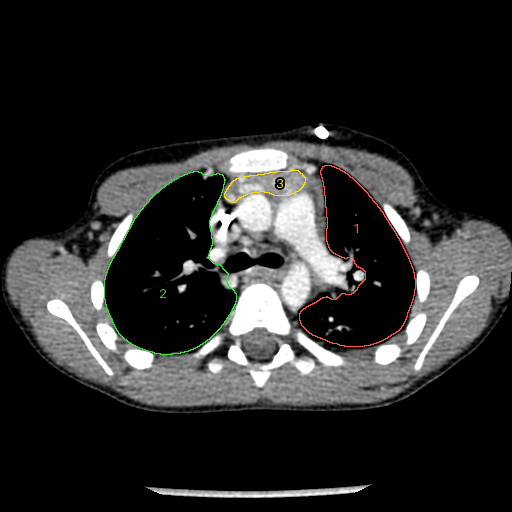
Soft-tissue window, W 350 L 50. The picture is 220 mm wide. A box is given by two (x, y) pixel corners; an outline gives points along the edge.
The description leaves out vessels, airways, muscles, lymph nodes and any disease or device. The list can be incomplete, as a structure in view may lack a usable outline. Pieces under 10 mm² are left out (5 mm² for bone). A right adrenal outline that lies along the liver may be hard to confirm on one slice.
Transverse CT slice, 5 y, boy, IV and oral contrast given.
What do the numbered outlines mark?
1: left lung
2: right lung
3: thymus
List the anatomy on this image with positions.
| Organ or tissue | Where |
|---|---|
| Right lung | outline (193, 171) (205, 175) (219, 173) (225, 179) (209, 221) (212, 245) (208, 255) (228, 273) (226, 281) (236, 293) (236, 301) (221, 327) (199, 346) (180, 353) (154, 353) (131, 344) (118, 333) (106, 308) (104, 279) (112, 258) (143, 206) (166, 184) |
| Thymus | outline (290, 170) (298, 170) (305, 177) (303, 186) (294, 193) (289, 195) (273, 195) (263, 191) (252, 192) (242, 196) (235, 202) (229, 201) (224, 197) (226, 189) (236, 178) |
| Vertebral canal | outline (256, 331) (267, 332) (271, 335) (273, 339) (275, 346) (274, 351) (272, 355) (266, 359) (253, 359) (248, 355) (246, 351) (246, 340) (251, 334) |
| Esophagus | (262, 268)-(284, 280) |
| Left lung | outline (324, 165) (344, 171) (368, 193) (395, 231) (413, 268) (414, 295) (403, 325) (387, 338) (370, 345) (344, 346) (329, 342) (309, 333) (299, 320) (299, 313) (306, 306) (322, 297) (335, 299) (341, 293) (350, 294) (365, 278) (365, 272) (351, 257) (341, 257) (328, 247) (325, 196) (320, 174) |
| Bone | outline (54, 299) (60, 300) (67, 306) (75, 322) (85, 334) (100, 357) (111, 370) (111, 374) (106, 372) (89, 350) (85, 342) (74, 327) (65, 319) (54, 315) (49, 311) (47, 308) (47, 304) (48, 302); (91, 281)-(103, 309); (97, 323)-(116, 349); (108, 215)-(131, 255); (125, 349)-(152, 369); (200, 337)-(218, 354); (208, 360)-(220, 371); (228, 345)-(247, 364); outline (264, 149) (272, 149) (283, 152) (286, 155) (285, 166) (278, 169) (263, 171) (240, 172) (232, 171) (230, 169) (232, 166) (230, 160) (236, 155) (253, 150); outline (254, 284) (264, 284) (275, 292) (289, 325) (287, 333) (283, 334) (269, 331) (264, 326) (256, 326) (244, 333) (236, 335) (230, 331) (240, 297) (248, 287); outline (284, 344) (287, 344) (289, 346) (293, 354) (293, 358) (295, 360) (302, 357) (310, 358) (313, 362) (313, 367) (307, 373) (303, 373) (288, 360) (280, 365) (269, 368) (267, 370) (269, 372) (269, 375) (263, 384) (260, 386) (257, 385) (251, 374) (251, 371) (262, 372) (264, 370) (262, 369) (262, 367) (267, 366) (273, 361) (281, 346); (298, 334)-(342, 365); (376, 344)-(399, 364); (384, 205)-(409, 241); (406, 314)-(425, 343); outline (470, 275) (474, 275) (478, 279) (478, 284) (474, 290) (468, 294) (452, 310) (436, 338) (423, 357) (421, 366) (417, 369) (415, 367) (416, 362) (450, 306) (458, 285) (466, 276); (417, 270)-(429, 301) |
| Body surface (skin) | outline (309, 124) (344, 126) (389, 143) (407, 157) (441, 200) (510, 231) (510, 303) (487, 337) (466, 357) (412, 395) (374, 409) (179, 414) (147, 411) (115, 400) (60, 372) (33, 348) (1, 300) (1, 260) (22, 242) (71, 223) (82, 211) (97, 178) (110, 164) (130, 153) (161, 144) (274, 132) |